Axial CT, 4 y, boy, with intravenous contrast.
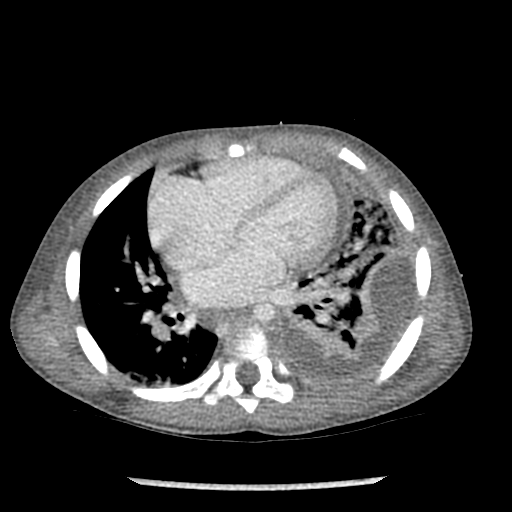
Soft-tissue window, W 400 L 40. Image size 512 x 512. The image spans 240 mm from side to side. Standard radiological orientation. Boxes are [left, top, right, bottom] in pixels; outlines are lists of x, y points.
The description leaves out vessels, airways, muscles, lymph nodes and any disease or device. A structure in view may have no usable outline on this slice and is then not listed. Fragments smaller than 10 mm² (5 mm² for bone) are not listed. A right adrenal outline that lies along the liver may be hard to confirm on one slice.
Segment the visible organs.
| Label | Position |
|---|---|
| Right lung | outline 148,171 151,177 145,196 145,229 149,243 146,266 131,257 132,238 128,232 121,247 123,255 118,259 132,268 142,294 158,294 158,288 165,288 165,292 156,308 149,307 148,300 123,303 128,306 145,305 138,322 140,327 147,327 157,341 153,348 156,356 175,338 188,344 192,334 199,330 215,337 209,359 190,379 185,376 188,361 185,355 180,358 182,364 174,373 119,368 92,334 82,307 80,265 86,241 102,213 |
| Heart | outline 284,156 316,164 329,176 337,190 339,219 329,251 299,281 265,300 219,309 191,304 180,293 148,234 148,203 155,184 174,170 203,162 |
| Esophagus | [211, 309, 252, 325] |
| Vertebral canal | [235, 362, 259, 384] |
| Left lung | [370, 224, 389, 245] |
| Bone | [65, 252, 79, 299]; outline 79,326 84,328 89,333 103,354 106,363 105,373 98,370 85,354 77,336 76,328; outline 125,176 130,177 126,185 100,212 95,215 93,213 93,210 102,194 109,187; outline 216,361 218,363 219,374 205,391 198,397 189,397 179,401 158,401 143,398 134,392 134,389 138,388 154,389 164,387 177,387 189,384 201,377; outline 232,362 236,364 234,372 235,379 242,388 241,392 236,396 232,396 229,394 225,394 222,396 219,395 216,398 215,403 207,403 205,401 205,397 217,393 216,388 223,377 223,368 225,365; [229, 144, 243, 156]; [236, 398, 257, 412]; outline 250,329 255,333 257,332 257,329 264,337 265,355 271,362 271,375 278,383 287,384 291,387 293,393 290,400 281,402 269,397 258,397 253,392 253,387 260,379 258,365 252,359 243,357 241,355 243,352 238,349 242,343 241,341 250,339; [279, 363, 287, 373]; [338, 148, 365, 169]; outline 418,317 422,318 422,325 418,338 409,355 392,374 385,379 379,380 381,369 397,345 397,343 401,339 409,325; outline 391,191 396,192 409,208 413,218 413,228 411,230 405,227 395,212 389,197; [415, 247, 430, 296] |
| Body surface (skin) | outline 279,123 326,126 359,138 396,165 422,195 448,241 469,304 471,340 457,370 435,390 399,410 359,423 289,438 251,434 183,437 151,431 116,420 60,391 37,374 23,358 14,338 12,310 42,238 78,186 113,158 159,136 200,128 |